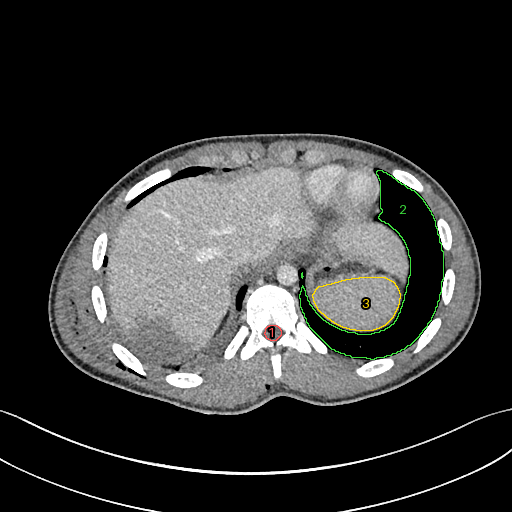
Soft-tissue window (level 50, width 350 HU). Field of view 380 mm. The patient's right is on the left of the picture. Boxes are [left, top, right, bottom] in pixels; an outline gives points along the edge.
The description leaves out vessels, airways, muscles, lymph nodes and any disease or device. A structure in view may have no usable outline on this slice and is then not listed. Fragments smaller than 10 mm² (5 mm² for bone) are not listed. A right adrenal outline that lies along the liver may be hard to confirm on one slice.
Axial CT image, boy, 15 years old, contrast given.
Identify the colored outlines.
1: vertebral canal
2: left lung
3: spleen
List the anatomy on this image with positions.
The vertebral canal is at [264, 325, 281, 340]. Right lung at outline 194,166 199,166 203,168 204,171 196,175 188,175 186,177 174,177 182,170; [237, 289, 244, 302]. The left lung is at outline 377,170 386,172 414,190 431,211 443,251 443,279 435,311 419,336 396,353 370,359 351,357 331,349 306,322 299,294 302,285 315,311 330,324 348,332 378,332 396,319 408,283 410,258 399,234 378,218 382,210. Heart at outline 331,163 359,164 374,173 379,184 379,197 372,210 364,217 358,219 332,217 317,210 311,204 304,188 304,176 314,168. Esophagus at [278, 240, 311, 260]. Liver: outline 277,165 290,166 301,175 302,192 313,221 310,236 284,239 268,254 232,275 228,284 228,306 203,346 194,354 173,362 157,362 139,354 118,333 107,297 106,263 112,238 120,224 139,202 167,184 197,176 242,173; outline 366,223 375,223 386,227 400,242 407,263 407,274 404,282 378,265 351,259 341,254 336,242 338,233 344,228. The spleen is at outline 359,277 385,277 395,283 400,293 399,304 393,317 385,325 373,330 342,327 321,313 313,301 312,294 318,286. Stomach: outline 334,254 339,254 349,260 372,264 375,267 375,273 370,275 347,277 319,284 312,289 309,288 305,279 309,267 320,258. Bone at [91, 286, 106, 321]; [92, 233, 107, 269]; outline 115,343 124,347 139,361 145,374 139,373 128,367 114,353 112,346; outline 166,169 170,172 168,177 148,187 128,200 125,198 128,192 137,183 156,172; [166, 373, 202, 388]; outline 243,326 247,328 248,332 234,355 228,359 224,356 226,348; outline 266,285 282,288 289,293 294,300 294,309 297,315 295,324 302,322 325,346 325,353 318,352 311,344 309,345 311,350 308,353 300,352 291,346 278,345 277,342 285,330 272,318 261,331 261,334 273,345 261,347 246,359 240,357 252,331 246,321 247,301 252,292; [271, 354, 281, 377]; [357, 359, 393, 377]; outline 395,170 400,170 411,174 421,184 422,189 420,191 415,189 396,178 393,174; outline 436,318 440,320 440,326 437,331 419,351 415,352 414,351 417,347 418,340 421,335 430,323; [438, 219, 452, 249]; [442, 269, 455, 303]. The body surface (skin) is at outline 248,134 330,134 369,142 409,160 447,193 473,239 481,287 471,326 445,358 394,389 350,403 319,405 293,397 275,397 242,413 218,414 194,411 106,383 82,371 64,355 50,327 50,287 62,254 98,201 124,175 159,152 204,138.